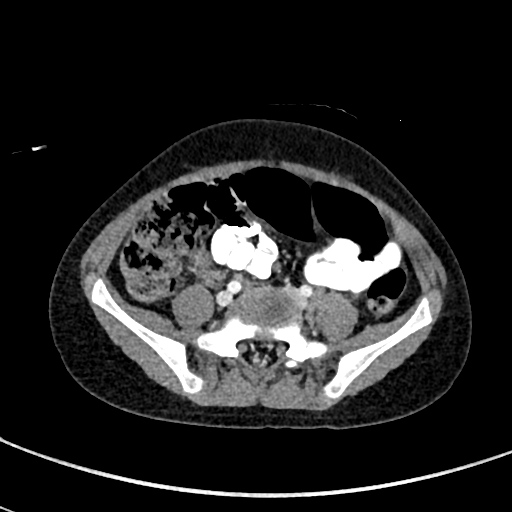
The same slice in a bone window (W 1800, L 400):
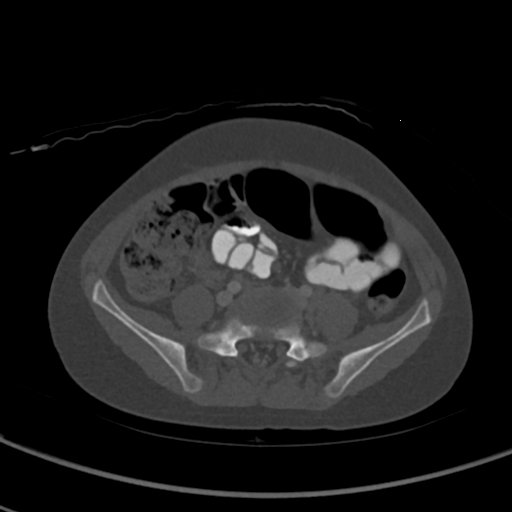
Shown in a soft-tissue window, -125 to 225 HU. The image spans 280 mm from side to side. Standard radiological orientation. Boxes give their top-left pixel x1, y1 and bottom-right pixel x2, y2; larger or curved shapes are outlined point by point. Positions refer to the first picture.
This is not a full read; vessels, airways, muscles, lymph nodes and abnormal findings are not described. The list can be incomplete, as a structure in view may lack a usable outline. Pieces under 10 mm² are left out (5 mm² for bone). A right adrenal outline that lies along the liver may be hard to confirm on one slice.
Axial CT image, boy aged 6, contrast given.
On this slice:
| Organ or tissue | Where |
|---|---|
| Small intestine | outline [234, 172, 243, 175, 246, 209, 277, 246, 279, 256, 267, 278, 259, 278, 240, 269, 230, 269, 221, 287, 211, 289, 184, 263, 209, 239, 218, 223, 218, 218, 206, 205, 210, 192, 208, 181, 212, 177]; outline [342, 238, 355, 241, 370, 254, 378, 252, 388, 242, 394, 242, 401, 249, 399, 263, 373, 278, 361, 290, 337, 289, 308, 281, 304, 277, 302, 269, 308, 256, 332, 240]; 28.2 cm² |
| Large intestine | outline [197, 180, 208, 187, 205, 206, 214, 215, 216, 223, 206, 240, 183, 259, 186, 282, 173, 295, 153, 303, 134, 299, 126, 290, 119, 268, 120, 251, 132, 225, 143, 208, 159, 194, 173, 186]; outline [260, 165, 285, 169, 304, 179, 311, 189, 315, 182, 321, 182, 366, 198, 381, 215, 386, 241, 376, 251, 369, 251, 352, 237, 330, 233, 320, 223, 313, 200, 311, 208, 317, 230, 315, 243, 301, 243, 281, 234, 253, 215, 246, 205, 244, 174]; outline [402, 262, 405, 262, 408, 274, 405, 290, 396, 306, 387, 315, 383, 317, 377, 317, 371, 313, 367, 305, 365, 296, 366, 288, 372, 281, 399, 266]; 49.7 cm² |
| Bones | outline [98, 280, 101, 280, 119, 308, 134, 321, 154, 333, 183, 345, 187, 370, 201, 380, 201, 386, 197, 391, 185, 391, 175, 372, 147, 342, 113, 314, 92, 300, 94, 284]; outline [233, 319, 237, 319, 245, 325, 257, 327, 251, 337, 239, 339, 235, 343, 235, 347, 238, 351, 238, 354, 235, 357, 221, 356, 199, 345, 198, 339, 201, 336, 222, 330]; outline [289, 326, 297, 326, 299, 329, 299, 334, 307, 343, 314, 342, 322, 344, 325, 347, 325, 351, 317, 356, 308, 357, 302, 361, 296, 361, 294, 365, 288, 366, 286, 364, 287, 362, 289, 362, 292, 359, 286, 355, 286, 352, 289, 349, 290, 344, 283, 339, 276, 338, 271, 330, 277, 330, 279, 328]; outline [424, 298, 428, 302, 431, 318, 430, 322, 377, 355, 338, 396, 329, 396, 325, 388, 337, 374, 340, 360, 350, 352, 377, 343, 394, 334, 411, 318] |
| Skin surface | outline [238, 118, 296, 121, 348, 138, 380, 160, 437, 225, 461, 268, 469, 295, 472, 326, 469, 350, 459, 375, 433, 403, 407, 417, 356, 429, 225, 429, 169, 423, 128, 413, 96, 398, 70, 375, 54, 344, 48, 315, 52, 281, 68, 244, 100, 204, 166, 147, 194, 130] |